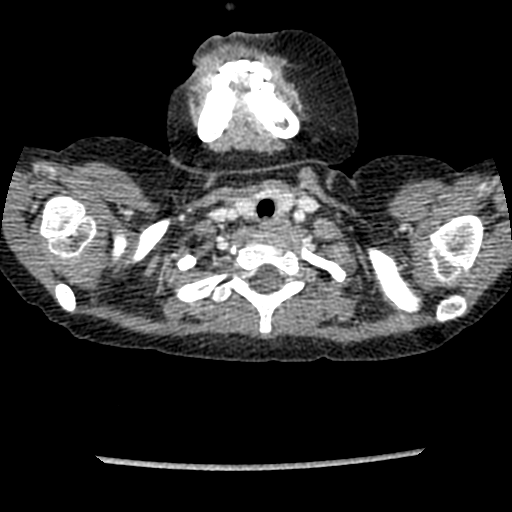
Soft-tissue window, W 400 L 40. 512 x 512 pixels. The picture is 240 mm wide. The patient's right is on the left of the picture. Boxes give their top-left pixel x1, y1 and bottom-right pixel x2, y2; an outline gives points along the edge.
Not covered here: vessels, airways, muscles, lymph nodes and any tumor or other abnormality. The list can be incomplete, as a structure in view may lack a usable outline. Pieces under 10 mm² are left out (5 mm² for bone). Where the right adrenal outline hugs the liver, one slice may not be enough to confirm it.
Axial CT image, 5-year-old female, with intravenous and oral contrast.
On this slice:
[{"structure": "spinal canal", "location": ["x1=251 y1=265 x2=281 y2=295"]},
{"structure": "bones", "location": ["x1=40 y1=196 x2=95 y2=257", "x1=55 y1=284 x2=75 y2=310", "x1=114 y1=235 x2=125 y2=255", "outline [163, 221, 167, 224, 161, 237, 143, 257, 137, 258, 135, 256, 138, 246, 140, 244, 140, 236, 143, 231, 151, 225]", "x1=177 y1=255 x2=195 y2=270", "outline [222, 274, 225, 276, 215, 285, 217, 288, 232, 280, 234, 276, 237, 276, 252, 291, 266, 296, 279, 291, 291, 281, 301, 282, 303, 286, 299, 291, 282, 301, 273, 309, 269, 323, 271, 327, 269, 331, 262, 332, 260, 331, 261, 316, 258, 309, 233, 287, 229, 289, 229, 295, 223, 300, 215, 300, 213, 298, 213, 289, 208, 295, 192, 302, 187, 302, 180, 298, 179, 291, 186, 284]", "outline [242, 59, 258, 62, 263, 67, 263, 80, 273, 86, 275, 97, 295, 116, 298, 128, 291, 137, 282, 138, 275, 135, 250, 108, 246, 97, 252, 91, 249, 84, 250, 75, 253, 72, 248, 70, 237, 72, 235, 80, 231, 79, 227, 85, 233, 95, 232, 106, 226, 125, 219, 136, 211, 141, 200, 138, 198, 122, 212, 89, 211, 81, 225, 64]", "outline [255, 244, 271, 246, 279, 250, 281, 252, 276, 253, 276, 256, 283, 256, 287, 252, 291, 252, 297, 258, 297, 270, 292, 274, 288, 274, 285, 272, 282, 273, 283, 271, 272, 263, 264, 262, 260, 264, 252, 274, 242, 277, 243, 275, 248, 274, 251, 271, 242, 267, 239, 260, 239, 255, 247, 247, 251, 247, 252, 249]", "outline [304, 246, 313, 254, 337, 264, 345, 273, 343, 280, 338, 281, 326, 269, 314, 265, 306, 259, 304, 259, 301, 256, 301, 250]", "outline [374, 251, 379, 251, 391, 258, 398, 276, 404, 283, 408, 291, 417, 299, 418, 305, 415, 310, 407, 311, 399, 308, 386, 295, 381, 281, 377, 276, 378, 275, 371, 258, 371, 253]", "outline [466, 215, 476, 217, 482, 226, 482, 237, 477, 255, 466, 271, 464, 270, 454, 278, 441, 280, 436, 276, 432, 267, 433, 264, 430, 261, 429, 250, 434, 246, 430, 236, 453, 219]", "x1=437 y1=296 x2=465 y2=320"]},
{"structure": "skin surface", "location": ["outline [288, 29, 318, 37, 339, 58, 357, 109, 359, 158, 412, 154, 455, 166, 483, 163, 494, 170, 510, 208, 510, 291, 484, 316, 442, 345, 402, 358, 380, 361, 220, 361, 114, 347, 82, 339, 48, 318, 1, 277, 1, 208, 18, 163, 28, 150, 61, 147, 95, 136, 118, 136, 147, 144, 157, 143, 164, 135, 170, 95, 206, 41, 229, 33]"]}]